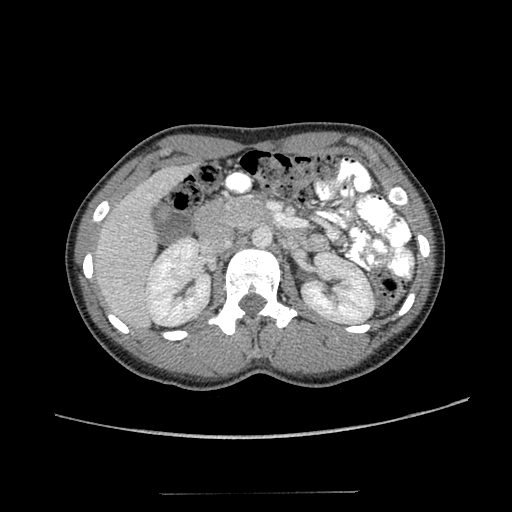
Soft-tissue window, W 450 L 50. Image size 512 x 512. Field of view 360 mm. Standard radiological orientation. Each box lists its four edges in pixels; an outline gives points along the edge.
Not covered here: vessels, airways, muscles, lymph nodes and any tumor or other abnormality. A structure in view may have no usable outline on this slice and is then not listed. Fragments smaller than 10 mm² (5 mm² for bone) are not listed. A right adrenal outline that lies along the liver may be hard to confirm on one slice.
Transverse CT slice, girl, 16 years old, with intravenous and oral contrast.
Anatomy:
- Vertebral canal: left=240, top=293, right=264, bottom=313
- Liver: outline (194, 162) (147, 209) (154, 238) (154, 249) (143, 284) (149, 325) (146, 328) (134, 327) (113, 311) (96, 278) (95, 252) (102, 228) (116, 206) (149, 176) (165, 168); area 33.6 cm²
- Gallbladder: left=150, top=211, right=193, bottom=244; area 4.7 cm²
- Pancreas: left=225, top=197, right=272, bottom=227; area 5.8 cm²
- Duodenum: left=195, top=201, right=224, bottom=230; area 3.0 cm²
- Small bowel: left=224, top=172, right=251, bottom=193; left=303, top=233, right=330, bottom=250; outline (345, 156) (359, 160) (366, 167) (372, 178) (371, 190) (406, 221) (411, 233) (406, 245) (414, 255) (411, 278) (394, 273) (386, 264) (365, 269) (348, 259) (348, 232) (315, 213) (316, 208) (340, 208) (348, 203) (342, 197) (322, 201) (315, 187) (317, 181) (332, 182) (340, 176); area 35.7 cm²
- Large bowel: outline (248, 149) (304, 155) (342, 152) (343, 155) (337, 176) (334, 179) (315, 179) (312, 183) (315, 196) (309, 198) (302, 208) (259, 194) (247, 174) (233, 169) (226, 174) (222, 185) (207, 195) (196, 208) (173, 209) (165, 219) (155, 218) (155, 203) (198, 165) (205, 161) (225, 161); left=369, top=267, right=407, bottom=311; area 36.9 cm²
- Right kidney: outline (185, 237) (191, 237) (199, 244) (201, 261) (211, 277) (210, 298) (205, 308) (189, 321) (177, 326) (161, 326) (152, 320) (148, 311) (145, 295) (148, 271) (168, 246); area 22.4 cm²
- Left kidney: outline (323, 251) (332, 252) (354, 264) (366, 276) (373, 292) (374, 309) (365, 321) (357, 324) (332, 321) (312, 310) (302, 299) (301, 285) (318, 278) (314, 257); area 18.9 cm²
- Bone: left=83, top=254, right=93, bottom=277; left=93, top=201, right=108, bottom=221; left=108, top=314, right=128, bottom=333; left=163, top=330, right=187, bottom=340; outline (244, 249) (265, 250) (270, 252) (277, 261) (280, 279) (276, 301) (297, 312) (287, 325) (278, 327) (275, 318) (260, 313) (267, 300) (255, 292) (246, 293) (239, 300) (237, 304) (244, 313) (235, 320) (235, 330) (232, 334) (224, 333) (215, 323) (208, 323) (210, 319) (218, 316) (224, 306) (225, 276) (228, 265) (231, 259); left=346, top=324, right=369, bottom=333; left=388, top=187, right=407, bottom=205; left=399, top=294, right=414, bottom=315; left=417, top=235, right=429, bottom=256
- Body surface (skin): outline (298, 122) (341, 122) (376, 132) (395, 150) (429, 196) (441, 224) (445, 258) (439, 290) (420, 328) (395, 355) (376, 369) (328, 387) (305, 387) (257, 374) (219, 389) (192, 391) (141, 377) (124, 367) (86, 326) (68, 282) (66, 242) (74, 216) (87, 194) (128, 151) (167, 128) (214, 124) (251, 129)